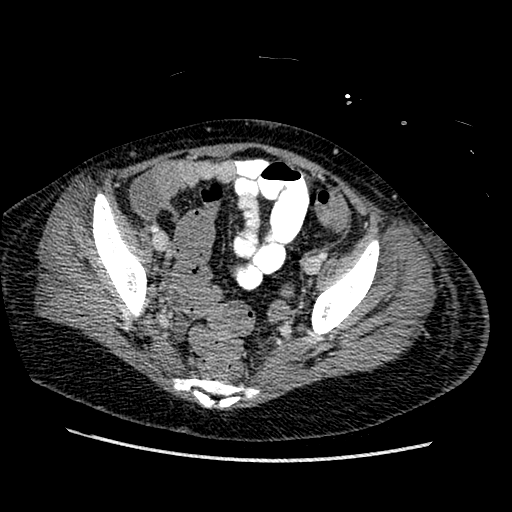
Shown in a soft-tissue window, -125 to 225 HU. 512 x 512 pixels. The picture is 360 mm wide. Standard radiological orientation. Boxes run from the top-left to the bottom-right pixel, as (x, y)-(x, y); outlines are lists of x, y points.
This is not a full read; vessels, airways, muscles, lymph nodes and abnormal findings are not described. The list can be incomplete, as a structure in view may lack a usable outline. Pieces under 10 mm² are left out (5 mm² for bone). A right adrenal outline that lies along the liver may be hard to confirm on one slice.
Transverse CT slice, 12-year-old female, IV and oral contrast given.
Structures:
- Large intestine: outline (179, 159) (210, 162) (224, 184) (225, 201) (215, 219) (210, 266) (218, 286) (251, 308) (254, 319) (246, 335) (227, 333) (204, 319) (190, 317) (181, 309) (171, 284) (170, 246) (174, 223) (165, 211) (152, 220) (145, 220) (136, 215) (130, 203) (129, 188) (141, 174); outline (286, 282) (293, 282) (295, 284) (297, 290) (296, 302) (288, 317) (281, 323) (274, 324) (268, 319) (268, 310) (276, 299) (280, 288); outline (321, 185) (333, 186) (337, 188) (342, 192) (347, 200) (351, 213) (351, 221) (348, 227) (341, 232) (335, 233) (328, 231) (316, 221) (312, 214) (309, 195) (314, 188)
- Rectum: outline (194, 324) (202, 324) (241, 341) (242, 350) (239, 361) (243, 367) (242, 375) (234, 379) (217, 380) (205, 377) (199, 372) (198, 359) (190, 346) (188, 337) (189, 331)
- Small intestine: outline (254, 159) (280, 160) (303, 171) (308, 182) (308, 194) (299, 229) (284, 246) (283, 263) (274, 271) (265, 273) (254, 289) (246, 289) (232, 277) (237, 260) (234, 237) (245, 224) (245, 219) (238, 208) (233, 186) (221, 176) (218, 165) (224, 160)
- Skeleton: outline (99, 194) (107, 200) (121, 239) (136, 257) (146, 275) (145, 298) (138, 315) (127, 308) (111, 282) (111, 278) (97, 252) (93, 236) (93, 214) (96, 198); outline (194, 378) (197, 380) (217, 381) (225, 385) (242, 389) (239, 391) (226, 394) (219, 393) (216, 391) (208, 391) (199, 385) (193, 384) (187, 390) (177, 389) (174, 386) (176, 383) (175, 380) (177, 379) (184, 381); (194, 391)-(213, 406); (219, 396)-(239, 406); (246, 389)-(258, 397); outline (373, 241) (376, 241) (378, 245) (378, 259) (372, 282) (365, 295) (335, 327) (325, 333) (317, 334) (313, 329) (311, 319) (317, 298) (355, 265) (365, 249)
- Outer skin contour: outline (230, 118) (288, 124) (340, 146) (379, 175) (468, 266) (485, 297) (489, 336) (479, 364) (461, 384) (430, 403) (354, 435) (293, 443) (232, 444) (164, 433) (114, 419) (66, 399) (33, 379) (16, 344) (1, 294) (0, 239) (4, 214) (23, 198) (101, 152) (167, 130)